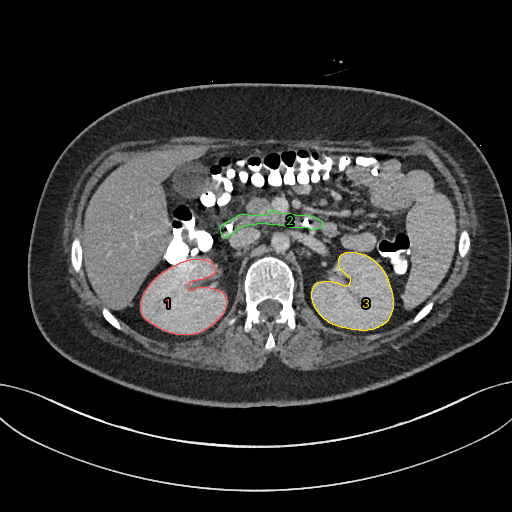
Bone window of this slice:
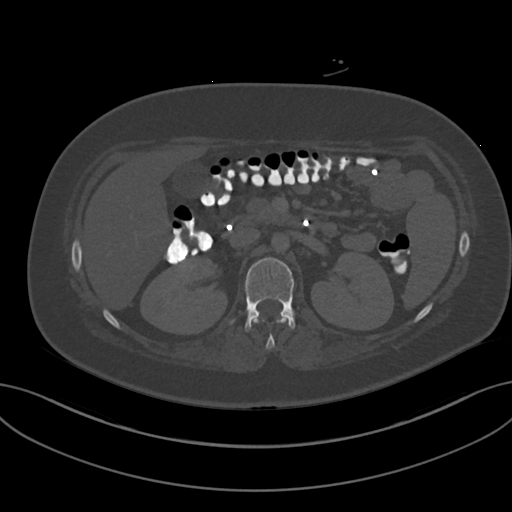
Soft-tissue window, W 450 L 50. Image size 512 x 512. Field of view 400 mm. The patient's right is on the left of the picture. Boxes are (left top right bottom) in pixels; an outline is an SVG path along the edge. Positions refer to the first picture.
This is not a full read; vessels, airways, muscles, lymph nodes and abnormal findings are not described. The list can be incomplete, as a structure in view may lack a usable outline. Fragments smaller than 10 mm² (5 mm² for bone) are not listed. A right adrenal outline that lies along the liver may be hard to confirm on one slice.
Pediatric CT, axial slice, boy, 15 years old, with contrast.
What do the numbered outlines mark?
1: right kidney
2: duodenum
3: left kidney
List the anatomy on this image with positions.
- Spinal canal: (258 299 280 316)
- Liver: outline M193 145H206L208 148L203 155L178 165L160 184L170 234L161 258L123 309L110 308L96 293L85 267L84 222L92 197L100 185L130 159L146 152Z
- Gallbladder: (172 163 207 197)
- Spleen: outline M433 193L445 195L453 210L454 251L449 266L436 288L416 307L407 310L403 305V297L412 266V248L406 215L420 198Z
- Pancreas: (245 197 269 214)
- Duodenum: outline M271 209L278 213L310 215L321 220L323 222V225L320 228L310 229L307 227H290L277 224L257 223L242 226L227 237H224L220 232L219 228L222 224L239 214L265 215Z
- Small intestine: (293 185 310 193); (322 221 339 237); (341 232 375 251); outline M393 158L399 160L401 164L400 171L403 174L413 170L426 171L432 178L434 191L422 195L409 207L400 210H388L373 205L370 201L368 186L361 183L355 184L345 174L352 166L369 168Z
- Large intestine: outline M181 202L187 204L193 212L194 229L197 231L202 230L210 234L212 244L206 251H200L193 256L171 264L163 257L173 237L170 228V214L172 209Z; outline M285 149L369 155L377 161L370 166L351 165L328 179L315 182L266 187L237 182L225 204L207 206L201 202L200 196L211 175L209 166L214 160L223 157L242 159L251 154Z; (377 231 410 274)
- Right kidney: outline M190 259L210 261L215 272L203 279L191 281L189 289H217L224 294L226 307L223 314L204 330L193 334H175L146 320L141 314L140 301L147 287L159 274Z
- Left kidney: outline M345 252H356L370 257L387 276L393 297V308L388 320L378 327L367 330L341 327L328 322L314 307L311 291L317 282L332 281L345 286L349 283L350 278L338 266V258Z
- Bones: (71 240 82 270); (103 309 119 328); (245 258 295 330); (266 334 274 348); (414 303 431 321); (459 232 469 256)
- Skin surface: outline M206 84H328L377 90L420 102L459 127L487 161L510 217V295L493 329L467 349L384 387L343 399L296 407L229 409L162 399L99 377L60 354L38 327L28 291L32 228L54 165L85 128L111 110L149 94Z